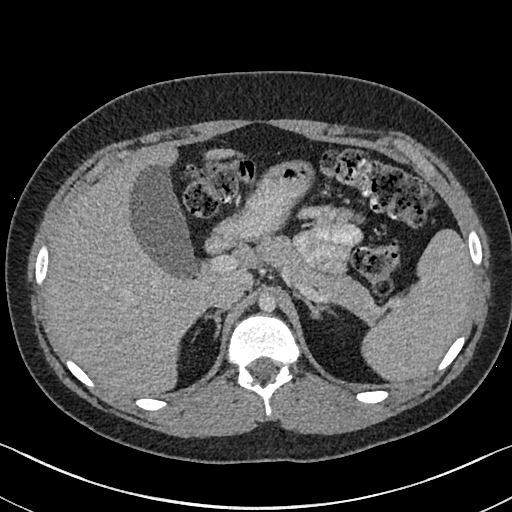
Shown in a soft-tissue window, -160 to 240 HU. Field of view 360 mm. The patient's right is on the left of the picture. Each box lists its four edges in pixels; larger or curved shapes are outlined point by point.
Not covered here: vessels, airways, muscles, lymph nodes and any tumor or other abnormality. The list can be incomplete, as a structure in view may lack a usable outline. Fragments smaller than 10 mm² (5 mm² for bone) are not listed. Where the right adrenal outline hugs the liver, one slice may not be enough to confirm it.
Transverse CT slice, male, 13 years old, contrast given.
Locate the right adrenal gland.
Outline (216, 309) (221, 309) (224, 311) (220, 314) (220, 331) (216, 338) (213, 340) (213, 336) (216, 331) (216, 322) (213, 318) (205, 319) (204, 314) (207, 312) (213, 312).
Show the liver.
Outline (162, 144) (178, 149) (176, 161) (168, 167) (154, 163) (141, 170) (129, 197) (129, 226) (145, 255) (168, 276) (183, 282) (193, 281) (199, 276) (202, 258) (207, 261) (207, 269) (211, 272) (234, 273) (239, 264) (233, 250) (241, 243) (263, 247) (270, 258) (259, 269) (248, 270) (253, 283) (245, 293) (231, 295) (209, 306) (183, 333) (178, 346) (177, 379) (173, 389) (162, 393) (129, 393) (104, 385) (60, 353) (46, 323) (44, 286) (52, 239) (71, 206) (135, 153); left=202, top=149, right=245, bottom=160.
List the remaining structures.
- Gallbladder: outline (154, 165) (165, 167) (169, 187) (198, 265) (197, 276) (190, 280) (178, 279) (160, 268) (144, 251) (132, 230) (130, 200) (134, 184) (145, 169)
- Large intestine: outline (225, 155) (252, 158) (257, 165) (255, 180) (250, 187) (241, 182) (233, 202) (223, 206) (214, 218) (198, 219) (189, 213) (183, 201) (182, 194) (186, 186) (184, 171) (190, 166) (202, 164) (211, 157); outline (347, 147) (362, 148) (378, 160) (418, 176) (432, 186) (436, 194) (436, 204) (428, 213) (424, 227) (410, 227) (386, 213) (372, 211) (358, 190) (330, 179) (321, 171) (319, 163) (326, 150); left=351, top=243, right=401, bottom=297
- Duodenum: left=203, top=234, right=235, bottom=255
- Stomach: outline (297, 158) (305, 159) (312, 164) (317, 179) (313, 189) (293, 209) (289, 222) (282, 230) (257, 243) (237, 241) (220, 232) (210, 233) (217, 223) (244, 206) (246, 196) (253, 190) (258, 176) (264, 170) (274, 164)
- Spinal canal: left=251, top=356, right=277, bottom=380
- Pancreas: outline (277, 235) (286, 236) (298, 255) (315, 271) (327, 274) (344, 274) (359, 282) (370, 294) (377, 308) (378, 317) (375, 324) (365, 323) (353, 312) (336, 303) (331, 295) (290, 279) (278, 269) (271, 261) (267, 248) (261, 243) (263, 240)
- Left adrenal gland: outline (293, 291) (299, 293) (313, 305) (328, 305) (335, 311) (339, 318) (337, 319) (324, 310) (321, 311) (323, 319) (317, 320) (310, 318) (310, 310) (307, 304) (303, 300) (295, 300) (292, 295)
- Small intestine: outline (320, 204) (350, 206) (361, 209) (365, 213) (364, 238) (361, 243) (352, 247) (346, 271) (324, 272) (315, 269) (302, 257) (294, 244) (293, 238) (296, 234) (316, 224) (313, 218) (296, 219) (296, 212) (300, 208)
- Spleen: outline (442, 229) (452, 229) (460, 236) (471, 260) (472, 290) (466, 320) (431, 372) (406, 381) (388, 380) (363, 359) (362, 344) (368, 332) (401, 305) (408, 290) (419, 279) (416, 270) (424, 251)
- Bones: left=35, top=248, right=48, bottom=282; outline (69, 361) (74, 363) (88, 377) (92, 385) (84, 383) (72, 373) (67, 364); left=136, top=398, right=165, bottom=410; outline (256, 316) (274, 318) (284, 324) (298, 350) (298, 355) (290, 362) (284, 363) (267, 355) (260, 355) (244, 366) (252, 378) (248, 383) (251, 386) (258, 385) (261, 388) (273, 384) (281, 369) (284, 366) (287, 367) (288, 375) (291, 377) (271, 393) (267, 402) (270, 408) (268, 414) (264, 398) (256, 391) (239, 383) (240, 366) (230, 359) (229, 354) (235, 329) (243, 321); left=357, top=391, right=387, bottom=403; outline (459, 338) (463, 338) (461, 348) (454, 358) (445, 367) (440, 369) (439, 366) (447, 352) (454, 342); left=469, top=232, right=481, bottom=263
- Skin surface: outline (261, 70) (320, 72) (382, 84) (421, 102) (455, 131) (485, 170) (510, 219) (510, 332) (481, 383) (446, 417) (406, 437) (343, 457) (311, 462) (196, 463) (161, 457) (116, 443) (61, 410) (40, 388) (22, 358) (10, 319) (4, 279) (6, 245) (14, 211) (28, 181) (50, 149) (74, 125) (109, 101) (166, 80)